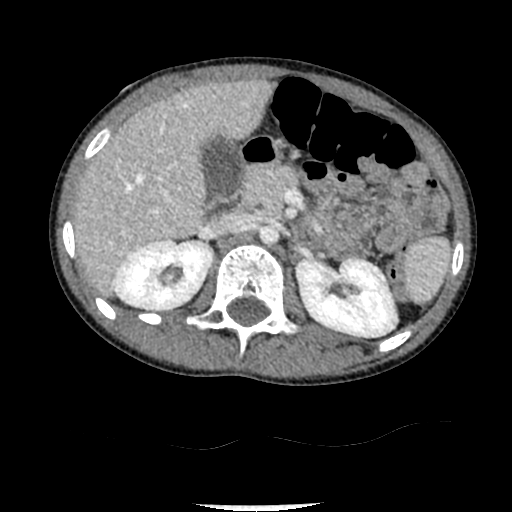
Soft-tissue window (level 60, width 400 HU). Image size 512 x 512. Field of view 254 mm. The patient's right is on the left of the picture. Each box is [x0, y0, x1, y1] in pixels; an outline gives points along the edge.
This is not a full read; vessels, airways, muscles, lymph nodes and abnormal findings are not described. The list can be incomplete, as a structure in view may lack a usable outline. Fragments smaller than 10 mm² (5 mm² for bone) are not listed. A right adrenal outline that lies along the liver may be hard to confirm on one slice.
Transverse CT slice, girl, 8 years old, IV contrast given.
Structures:
Vertebral canal: [227, 295, 268, 325]
Liver: outline 254,79 271,80 275,84 252,132 239,140 215,132 197,148 202,226 190,235 149,239 131,247 116,263 111,274 109,285 113,297 107,299 102,296 91,286 82,269 73,229 75,193 89,163 126,120 151,102 192,86; area 50.6 cm²
Gallbladder: [199, 134, 243, 206]; area 6.1 cm²
Spleen: [406, 235, 449, 303]; area 6.1 cm²
Pancreas: [245, 164, 299, 216]; area 4.7 cm²
Duodenum: outline 257,134 269,134 273,136 282,152 283,160 281,162 260,166 248,176 243,187 243,196 248,207 245,211 226,215 205,223 203,221 204,208 211,207 218,200 223,201 232,198 241,189 245,175 245,166 240,145 248,138; area 5.0 cm²
Small bowel: outline 306,158 331,164 337,171 360,177 370,185 387,182 400,168 418,160 424,161 440,181 451,204 445,230 408,238 390,254 374,246 367,257 349,255 334,260 311,251 290,231 292,222 307,202 297,171 299,163; area 28.6 cm²
Large bowel: outline 291,74 304,76 369,111 403,125 417,148 416,158 396,169 389,179 371,183 289,145 272,120 268,105 277,83; outline 407,241 409,242 404,253 403,273 405,294 410,303 399,304 396,301 386,275 384,263 387,260 392,259 396,251; area 25.2 cm²
Right kidney: outline 157,240 173,240 177,244 197,240 209,245 214,252 196,293 184,304 166,310 135,307 120,299 112,289 114,274 123,258 134,248; area 13.7 cm²
Left kidney: outline 303,257 318,258 336,271 342,261 351,257 362,258 376,265 391,291 399,318 397,326 380,337 363,337 334,330 316,321 301,299 295,274 295,266; area 15.7 cm²
Bone: [62, 222, 74, 256]; [85, 129, 109, 157]; [96, 298, 115, 319]; [139, 313, 160, 324]; outline 245,245 262,248 279,265 283,286 283,314 287,320 285,323 293,324 295,328 290,332 281,330 277,333 254,331 245,340 241,352 240,337 236,329 201,328 197,324 188,323 187,319 196,317 201,322 209,323 219,323 224,319 219,309 204,314 211,308 216,297 218,271 222,260 233,249 with a hole 243,294 254,294 263,300 271,309 271,313 250,327 236,323 228,315 226,306 236,296; [380, 331, 410, 351]; [451, 243, 463, 274]
Body surface (skin): outline 233,56 294,60 362,80 429,124 461,167 473,199 477,229 471,280 461,303 444,328 405,362 368,377 323,385 284,385 245,377 173,373 148,365 107,342 82,319 64,293 50,252 49,215 58,174 78,135 99,110 132,82 164,68